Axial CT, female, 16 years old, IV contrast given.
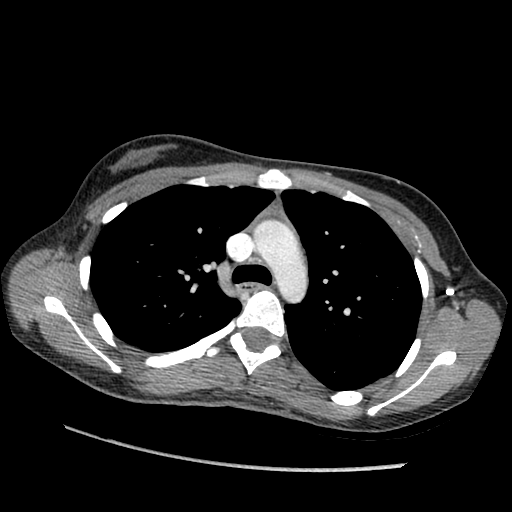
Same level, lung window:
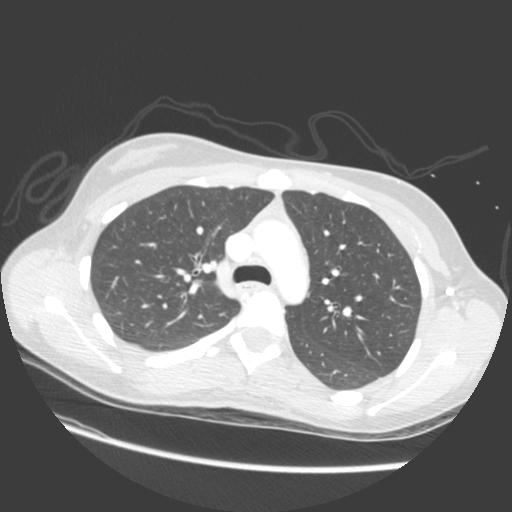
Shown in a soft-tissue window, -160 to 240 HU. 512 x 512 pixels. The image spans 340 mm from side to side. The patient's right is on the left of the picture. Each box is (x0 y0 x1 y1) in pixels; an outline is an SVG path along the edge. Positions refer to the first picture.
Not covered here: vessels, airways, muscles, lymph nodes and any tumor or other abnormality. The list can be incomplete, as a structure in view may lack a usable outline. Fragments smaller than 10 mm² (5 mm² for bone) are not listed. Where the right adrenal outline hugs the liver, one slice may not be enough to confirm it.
On this slice:
[{"structure": "right breast", "location": ["outline M155 135L189 136L232 150L236 155L224 162L204 165L170 164L147 169L118 182L91 200L80 193V187L90 170L109 152L132 140Z"]},
{"structure": "right lung", "location": ["outline M180 184L205 188L249 186L269 190L274 197L243 229L228 237L223 260L202 266L205 272L213 271L222 291L240 303L239 312L221 328L189 345L167 351H148L119 338L100 311L90 287L91 253L101 230L128 206Z"]},
{"structure": "esophagus", "location": ["(234 283 260 292)"]},
{"structure": "spinal canal", "location": ["(245 326 270 350)"]},
{"structure": "thymus", "location": ["outline M278 197L280 199L283 212L290 224L283 218L273 214H264L256 217Z"]},
{"structure": "left lung", "location": ["outline M286 190H302L310 194L322 192L368 208L387 225L411 259L421 294L413 340L392 371L360 387H329L296 356L292 348L286 307L300 304L309 295L310 264L300 234L284 206L282 195Z with a hole M325 299L334 306L331 312L323 302Z with a hole M347 305L352 309L349 316L341 312Z"]},
{"structure": "bones", "location": ["outline M46 296L55 297L61 302L67 314L77 326L83 336L97 350L119 367L120 370L118 372H115L110 365L81 338L73 325L64 316L55 312H50L46 309L44 303V298Z", "(79 257 90 288)", "outline M96 313L99 314L108 325L112 334L111 338L114 345L109 344L97 330L93 322V317Z", "(102 203 126 222)", "outline M264 290L276 297L282 310L283 333L280 336L260 325H244L239 327L235 324L228 333L208 348L209 350L213 348L216 350L213 355L209 356L206 350L198 358H191L164 367H154L146 363L148 358L152 356L176 352L225 328L231 322L235 324L243 313L248 300L254 294Z", "(191 177 206 185)", "outline M236 333L240 334L245 344V348L248 351L261 353L268 346L276 345L280 352L276 357L262 362L257 365L251 373H248L247 368L240 359L238 353L234 349L230 341V338Z", "(259 169 291 188)", "(332 391 361 406)", "(344 191 367 204)", "outline M444 351L455 352L456 358L451 364H440L435 366L416 386L407 393L381 407L374 414L371 415L368 413V410L373 406L386 402L415 383L422 376L435 358Z", "outline M417 339L420 341V345L416 356L407 369L402 374L397 376L396 373L399 367L406 357L412 344Z", "outline M416 258L424 267L428 278V292L425 297L422 292V286L414 264Z"]},
{"structure": "skin surface", "location": ["outline M156 134L189 136L265 158L374 172L405 182L424 194L444 214L470 259L499 289L505 300L497 339L469 395L444 413L402 429L386 433H347L235 407L122 401L85 386L22 344L12 331L1 296V268L25 241L65 211L84 178L101 158L126 142Z"]}]